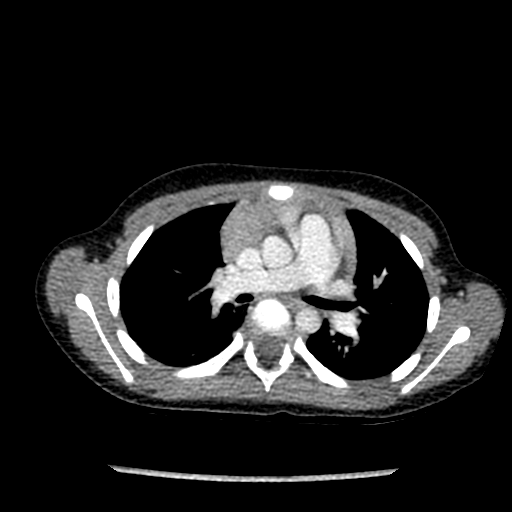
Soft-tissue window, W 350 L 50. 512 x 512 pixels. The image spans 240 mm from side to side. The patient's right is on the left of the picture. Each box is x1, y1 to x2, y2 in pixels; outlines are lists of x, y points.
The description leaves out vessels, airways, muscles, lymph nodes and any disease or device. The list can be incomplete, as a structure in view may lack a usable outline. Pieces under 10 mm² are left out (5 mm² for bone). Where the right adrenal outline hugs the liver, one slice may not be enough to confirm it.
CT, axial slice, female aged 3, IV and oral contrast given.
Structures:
Spinal canal: outline [266, 333, 269, 333, 276, 337, 279, 340, 283, 350, 283, 355, 277, 361, 272, 363, 263, 362, 253, 352, 253, 348, 256, 342, 260, 337]
Right lung: outline [224, 204, 230, 209, 218, 231, 221, 264, 200, 290, 210, 291, 209, 305, 213, 318, 229, 304, 241, 320, 231, 332, 229, 342, 212, 355, 184, 365, 165, 363, 152, 357, 130, 335, 121, 310, 122, 279, 154, 232, 193, 210]; x1=239 y1=295 x2=249 y2=300
Left lung: outline [351, 211, 361, 212, 374, 220, 400, 242, 418, 268, 428, 298, 425, 328, 415, 348, 389, 372, 371, 377, 351, 378, 338, 373, 318, 359, 307, 346, 308, 339, 324, 324, 330, 336, 338, 334, 346, 339, 343, 345, 338, 346, 344, 354, 361, 338, 360, 326, 363, 316, 368, 313, 363, 306, 358, 303, 342, 311, 318, 307, 307, 300, 316, 296, 331, 302, 358, 301, 358, 286, 354, 280, 358, 248, 348, 217] with a hole [384, 267, 388, 274, 374, 290, 371, 277]
Thymus: outline [301, 197, 315, 197, 332, 202, 345, 213, 355, 243, 356, 257, 353, 269, 350, 269, 346, 263, 340, 236, 331, 216, 322, 209, 312, 206, 291, 206, 284, 209, 277, 214, 275, 229, 266, 233, 257, 243, 239, 249, 232, 257, 227, 259, 224, 256, 220, 241, 222, 225, 232, 209, 240, 202, 248, 198, 288, 200]
Esophagus: x1=280 y1=292 x2=301 y2=313
Skeleton: outline [79, 293, 82, 293, 89, 299, 101, 332, 112, 351, 122, 365, 130, 373, 132, 377, 131, 381, 127, 381, 123, 376, 118, 365, 103, 343, 92, 319, 84, 310, 77, 306, 75, 298]; x1=107 y1=279 x2=118 y2=315; x1=117 y1=330 x2=143 y2=363; x1=127 y1=227 x2=152 y2=262; outline [238, 332, 242, 338, 241, 347, 233, 353, 216, 372, 211, 375, 193, 377, 184, 377, 180, 375, 180, 373, 183, 370, 206, 362, 218, 355, 232, 343]; outline [249, 344, 251, 344, 253, 353, 256, 358, 256, 367, 266, 373, 276, 372, 282, 367, 279, 362, 286, 347, 289, 348, 293, 358, 285, 370, 272, 381, 269, 386, 269, 389, 267, 390, 262, 379, 251, 369, 244, 356, 246, 348]; outline [263, 300, 273, 300, 277, 302, 287, 313, 287, 321, 285, 323, 280, 324, 277, 327, 263, 325, 263, 323, 255, 316, 255, 307, 258, 303]; x1=269 y1=186 x2=292 y2=200; outline [299, 337, 305, 348, 325, 368, 343, 381, 344, 384, 341, 387, 321, 381, 319, 379, 301, 354, 294, 349, 296, 340]; x1=393 y1=354 x2=419 y2=380; x1=401 y1=235 x2=423 y2=266; outline [462, 326, 465, 326, 469, 329, 469, 336, 467, 339, 451, 346, 437, 363, 419, 381, 406, 392, 403, 392, 403, 387, 413, 381, 427, 369, 441, 353, 456, 330]; x1=427 y1=298 x2=439 y2=330
Outer skin contour: outline [210, 162, 365, 172, 395, 182, 422, 199, 441, 220, 462, 261, 496, 284, 505, 298, 505, 312, 495, 344, 477, 378, 433, 405, 403, 415, 376, 419, 157, 409, 128, 403, 96, 385, 65, 355, 42, 321, 36, 304, 35, 286, 43, 261, 59, 243, 100, 223, 146, 182, 176, 168]